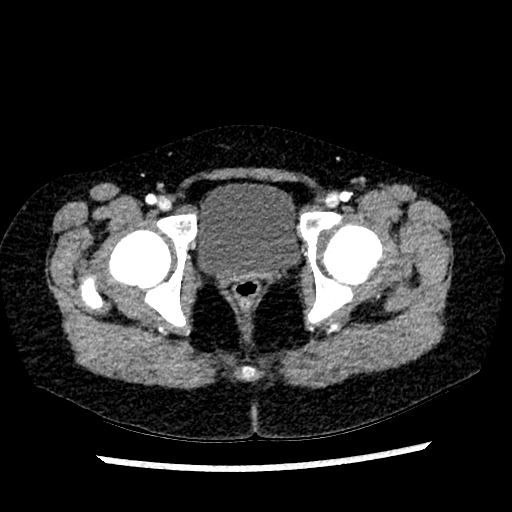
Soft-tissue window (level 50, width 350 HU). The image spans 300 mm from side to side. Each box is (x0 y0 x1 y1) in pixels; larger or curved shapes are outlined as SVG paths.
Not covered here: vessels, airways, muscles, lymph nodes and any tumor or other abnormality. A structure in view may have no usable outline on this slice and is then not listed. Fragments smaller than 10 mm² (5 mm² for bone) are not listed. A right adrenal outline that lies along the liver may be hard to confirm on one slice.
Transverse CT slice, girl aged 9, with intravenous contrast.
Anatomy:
Bladder at outline M240 183L272 186L290 197L299 249V261L295 265L227 275L209 274L200 267L202 204L214 190Z; area 27.8 cm². The rectum is at outline M243 280H254L257 281L260 285L251 307L245 315L240 311L232 292V286L237 282Z; area 2.3 cm². Uterus with cervix at (241 273 272 279). The head of the right femur is at outline M90 278L93 280V285L102 300V304L98 308H94L89 305L84 300L81 294L82 283Z; outline M136 230H146L156 234L166 246L170 259L165 275L156 284L144 288L116 279L110 270L112 251L121 239Z; area 10.8 cm². The head of the left femur is at outline M346 226H359L367 229L377 237L381 245L379 260L367 278L359 283H347L336 278L329 271L324 258L326 249L333 237Z; area 8.6 cm². The remaining bones are at outline M187 214H193L196 218V234L187 244L185 250L186 259L179 290L180 308L185 324L176 326L164 318L144 299L147 292L153 286L158 283L168 282L177 267L176 247L173 240L158 227L157 222L169 216Z; (244 368 253 373); outline M307 212H333L341 217L336 224L327 229H322L318 233L315 244V263L326 278L334 281L339 280L342 285L347 286L352 292V297L349 301L328 316L314 323L308 319V314L315 301L316 285L314 273L307 255L309 246L301 234L299 227L301 216Z. Body surface (skin) at outline M237 124L292 130L435 178L458 190L480 211L499 242L503 275L493 331L479 367L468 380L407 411L353 431L295 441L254 437L227 443L169 439L114 423L53 395L37 384L22 358L1 297V234L18 211L35 192L56 178L97 170L204 130Z.